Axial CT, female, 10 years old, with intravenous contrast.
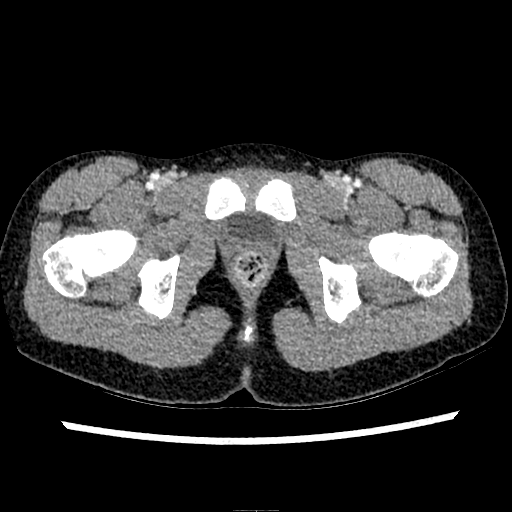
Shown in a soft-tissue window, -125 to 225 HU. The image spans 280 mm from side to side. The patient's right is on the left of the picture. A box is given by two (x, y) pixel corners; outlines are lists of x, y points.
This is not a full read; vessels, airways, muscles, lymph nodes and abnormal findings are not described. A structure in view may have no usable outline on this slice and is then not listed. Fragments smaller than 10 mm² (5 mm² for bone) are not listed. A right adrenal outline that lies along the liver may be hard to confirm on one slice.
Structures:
| Organ or tissue | Where |
|---|---|
| Upper right femur | outline (113, 229) (124, 230) (135, 237) (135, 248) (128, 259) (114, 269) (89, 277) (85, 282) (85, 293) (80, 297) (70, 297) (58, 291) (46, 275) (44, 252) (66, 237) |
| Bladder | outline (237, 211) (264, 212) (282, 223) (282, 231) (275, 237) (258, 241) (246, 241) (232, 238) (225, 233) (222, 224) (229, 214) |
| Rectum | outline (242, 251) (262, 252) (266, 254) (269, 258) (269, 268) (267, 274) (263, 281) (258, 285) (249, 286) (242, 283) (235, 277) (231, 270) (230, 261) (232, 257) (235, 254) |
| Upper left femur | outline (386, 233) (427, 235) (445, 242) (458, 258) (447, 284) (434, 295) (422, 296) (412, 289) (408, 279) (378, 265) (370, 255) (369, 242) (374, 236) |
| Remaining bones | outline (175, 255) (179, 257) (180, 262) (177, 268) (172, 309) (165, 317) (159, 318) (148, 312) (139, 303) (142, 287) (141, 279) (138, 274) (147, 261) (153, 259) (161, 262) (168, 260); outline (222, 178) (229, 179) (238, 186) (245, 198) (244, 208) (242, 210) (233, 211) (218, 219) (210, 219) (205, 214) (205, 207) (210, 186) (216, 180); outline (273, 179) (281, 180) (289, 184) (290, 186) (296, 215) (293, 219) (289, 221) (278, 219) (271, 214) (256, 209) (255, 200) (259, 191) (269, 181); outline (321, 257) (334, 264) (351, 265) (356, 273) (355, 281) (360, 303) (356, 308) (350, 311) (341, 322) (333, 320) (325, 311) (323, 301) (323, 276) (318, 261) |
| Body surface (skin) | outline (243, 143) (274, 144) (327, 159) (377, 152) (407, 152) (434, 158) (458, 172) (485, 207) (510, 282) (510, 297) (494, 335) (479, 348) (404, 387) (354, 403) (315, 409) (273, 407) (245, 395) (203, 405) (153, 405) (60, 376) (34, 364) (22, 353) (1, 299) (1, 235) (22, 194) (43, 170) (68, 156) (96, 150) (177, 158) |